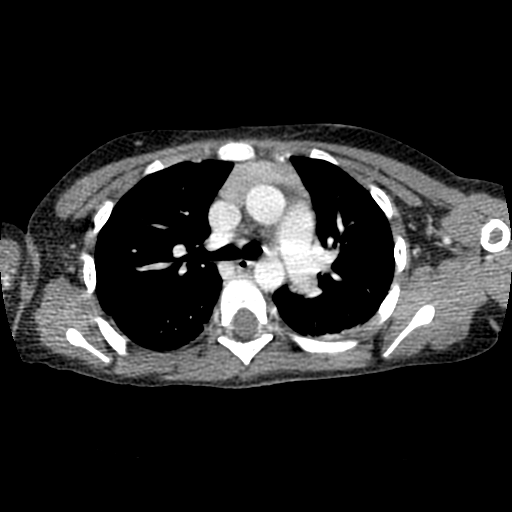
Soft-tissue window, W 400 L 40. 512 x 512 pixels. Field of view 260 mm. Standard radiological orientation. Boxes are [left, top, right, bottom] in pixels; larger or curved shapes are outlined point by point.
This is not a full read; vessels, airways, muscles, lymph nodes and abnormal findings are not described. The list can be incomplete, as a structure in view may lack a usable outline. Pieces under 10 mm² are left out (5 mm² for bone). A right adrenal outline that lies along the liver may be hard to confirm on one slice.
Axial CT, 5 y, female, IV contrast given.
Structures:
[{"structure": "right lung", "location": ["outline 208,160 228,162 231,168 207,208 209,231 192,250 201,247 217,254 219,259 206,261 215,266 221,285 208,318 194,337 170,349 147,347 129,336 116,321 116,315 106,311 100,302 96,289 98,237 116,205 146,177 184,162 201,164 with a hole 151,221 170,227 158,230 144,224 with a hole 179,242 184,243 190,252 184,257 188,261 188,271 182,277 177,275 178,262 171,257 171,247 with a hole 172,260 175,263 166,270 136,272 133,268 152,261"]},
{"structure": "thymus", "location": ["outline 255,160 286,162 289,164 299,179 307,197 278,183 263,180 256,181 248,188 240,205 234,204 221,197 220,190 230,173 238,166"]},
{"structure": "spinal canal", "location": ["[232, 310, 257, 338]"]},
{"structure": "esophagus", "location": ["[236, 259, 249, 270]"]},
{"structure": "left lung", "location": ["outline 293,157 323,160 348,175 379,207 391,233 393,272 385,294 368,317 337,331 297,331 284,320 274,301 274,294 283,287 296,296 314,300 323,292 319,282 321,276 335,282 343,281 332,266 341,251 341,243 332,235 324,239 318,235 318,217 312,196 292,162 with a hole 337,209 345,223 354,221 341,236 335,227"]},
{"structure": "bones", "location": ["outline 70,328 73,328 79,332 86,342 108,358 108,361 104,361 94,353 80,345 74,345 71,343 66,338 66,332", "[82, 255, 95, 293]", "[94, 201, 112, 232]", "outline 94,318 99,318 105,321 124,339 124,352 122,354 120,354 108,342 101,332 99,324", "[146, 160, 163, 172]", "outline 264,334 271,334 271,339 257,351 246,364 229,348 218,340 218,338 222,336 228,340 232,340 235,342 247,343 260,338", "[219, 143, 253, 159]", "[221, 280, 267, 327]", "outline 296,337 324,342 350,341 354,344 351,347 342,351 333,353 314,351 312,352 304,348 296,340", "[311, 149, 336, 163]", "[371, 187, 393, 216]", "outline 394,285 396,285 399,289 399,295 395,307 391,314 381,321 381,314 379,311 380,306", "outline 425,305 430,305 434,309 434,315 431,320 426,324 416,326 404,336 397,345 385,356 384,354 388,348 409,324 416,312", "[394, 237, 406, 271]", "[480, 219, 509, 252]"]},
{"structure": "skin surface", "location": ["outline 308,122 349,124 374,130 422,152 457,174 485,180 501,191 510,207 510,304 495,340 484,351 450,363 413,365 365,375 298,380 243,389 190,384 159,387 122,385 41,365 21,353 1,304 1,226 24,222 48,191 77,162 115,138 144,130 171,128 194,131"]}]